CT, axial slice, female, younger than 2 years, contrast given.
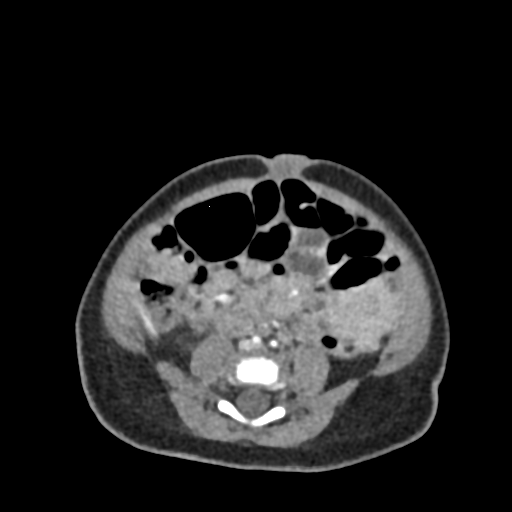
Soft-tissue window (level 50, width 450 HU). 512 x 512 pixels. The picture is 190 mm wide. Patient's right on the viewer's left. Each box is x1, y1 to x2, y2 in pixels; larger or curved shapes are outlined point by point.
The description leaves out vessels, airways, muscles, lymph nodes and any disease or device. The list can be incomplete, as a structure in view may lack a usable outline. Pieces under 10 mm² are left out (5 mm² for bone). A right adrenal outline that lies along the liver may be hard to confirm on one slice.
Structures:
| Structure | Location |
|---|---|
| Large bowel | outline [267, 178, 278, 184, 285, 217, 293, 230, 284, 261, 287, 273, 277, 277, 269, 263, 246, 256, 205, 261, 211, 279, 203, 293, 214, 304, 211, 321, 197, 339, 168, 340, 136, 292, 136, 277, 148, 238, 161, 224, 173, 224, 174, 216, 187, 206, 227, 192, 245, 190]; x1=316 y1=332 x2=362 y2=360 |
| Liver | x1=137 y1=302 x2=159 y2=339 |
| Small bowel | outline [283, 177, 299, 178, 319, 195, 369, 220, 398, 255, 403, 274, 399, 319, 395, 331, 381, 342, 377, 350, 365, 353, 358, 342, 328, 330, 318, 332, 311, 344, 301, 345, 264, 335, 235, 338, 212, 327, 216, 304, 205, 292, 213, 279, 211, 264, 247, 258, 268, 264, 277, 278, 289, 272, 286, 257, 294, 240, 294, 229, 286, 215, 278, 182, 278, 178] |
| Bone | x1=218 y1=400 x2=246 y2=422; x1=236 y1=357 x2=277 y2=385; x1=251 y1=406 x2=285 y2=425 |
| Body surface (skin) | outline [240, 154, 296, 154, 342, 164, 384, 190, 421, 235, 435, 263, 445, 296, 449, 353, 433, 418, 424, 432, 410, 443, 384, 455, 327, 471, 236, 469, 145, 451, 115, 436, 94, 414, 78, 369, 76, 314, 99, 257, 126, 219, 167, 182, 199, 164] |